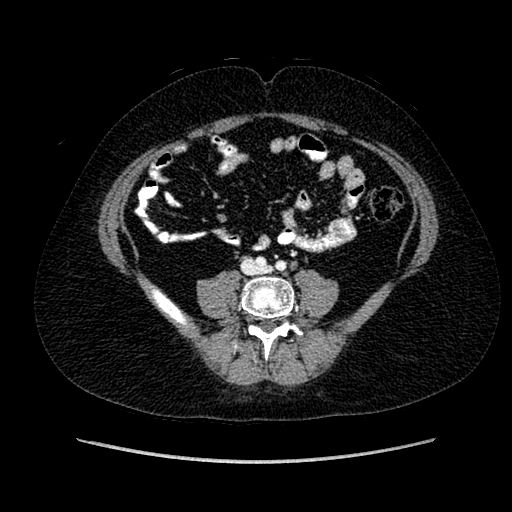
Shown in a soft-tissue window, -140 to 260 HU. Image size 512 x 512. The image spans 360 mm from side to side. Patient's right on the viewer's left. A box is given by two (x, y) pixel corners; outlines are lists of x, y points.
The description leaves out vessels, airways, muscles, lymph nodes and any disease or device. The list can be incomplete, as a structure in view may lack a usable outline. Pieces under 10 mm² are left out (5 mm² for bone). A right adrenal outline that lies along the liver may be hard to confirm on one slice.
Pediatric CT, axial slice, male aged 13, IV and oral contrast given.
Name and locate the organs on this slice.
The small intestine is at outline (180, 141) (186, 143) (186, 148) (173, 157) (164, 166) (162, 172) (169, 180) (168, 185) (171, 193) (186, 207) (183, 209) (169, 207) (164, 200) (165, 191) (159, 186) (157, 192) (147, 202) (146, 213) (154, 222) (176, 235) (199, 234) (220, 226) (228, 227) (244, 238) (240, 249) (229, 247) (214, 237) (203, 237) (193, 241) (175, 243) (165, 241) (151, 231) (136, 214) (136, 193) (144, 187) (144, 174) (164, 152); outline (214, 136) (230, 140) (238, 149) (252, 152) (254, 155) (254, 160) (252, 164) (249, 167) (246, 167) (242, 163) (240, 163) (237, 166) (237, 168) (230, 173) (220, 178) (217, 178) (215, 175) (215, 169) (218, 162) (222, 159) (222, 156) (220, 152) (211, 143) (211, 139); (254, 235)-(270, 251); outline (304, 134) (309, 134) (324, 144) (332, 161) (351, 159) (354, 167) (359, 168) (366, 179) (365, 192) (348, 217) (355, 226) (355, 234) (313, 252) (306, 251) (296, 242) (274, 242) (286, 228) (284, 214) (293, 207) (301, 192) (307, 192) (313, 206) (308, 210) (298, 210) (295, 217) (310, 233) (316, 232) (336, 216) (342, 200) (343, 181) (333, 176) (326, 182) (319, 182) (316, 178) (319, 164) (312, 162) (300, 148) (296, 147) (294, 152) (288, 155) (278, 153) (270, 156) (269, 149) (274, 140) (293, 139). Large intestine: (368, 184)-(405, 223). Skeleton: outline (156, 291) (168, 299) (178, 309) (183, 318) (183, 322) (177, 321) (159, 306) (154, 297) (154, 292); (241, 276)-(293, 317); outline (285, 323) (289, 326) (294, 325) (301, 332) (301, 334) (297, 333) (290, 327) (286, 335) (276, 336) (271, 343) (269, 353) (266, 358) (264, 355) (264, 344) (262, 340) (256, 335) (251, 334) (248, 331) (248, 328) (250, 326) (255, 326) (266, 333) (270, 333) (275, 328). Outer skin contour: outline (227, 64) (248, 67) (262, 76) (271, 76) (293, 64) (322, 66) (344, 73) (371, 84) (403, 107) (432, 141) (485, 233) (495, 259) (501, 294) (497, 326) (489, 347) (477, 366) (457, 385) (411, 407) (377, 415) (340, 415) (294, 422) (178, 419) (135, 411) (100, 399) (71, 383) (54, 364) (36, 326) (34, 287) (46, 241) (83, 168) (112, 126) (144, 98) (180, 76).